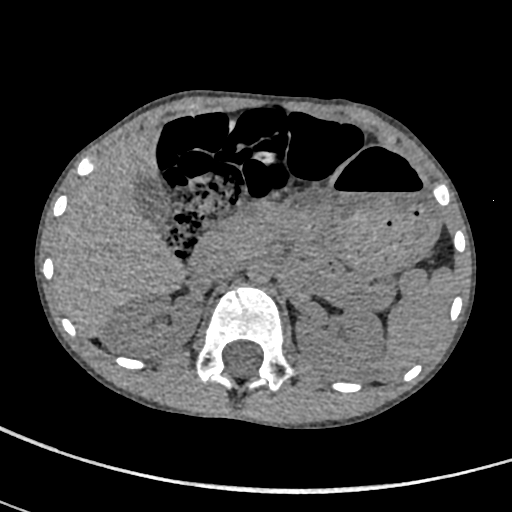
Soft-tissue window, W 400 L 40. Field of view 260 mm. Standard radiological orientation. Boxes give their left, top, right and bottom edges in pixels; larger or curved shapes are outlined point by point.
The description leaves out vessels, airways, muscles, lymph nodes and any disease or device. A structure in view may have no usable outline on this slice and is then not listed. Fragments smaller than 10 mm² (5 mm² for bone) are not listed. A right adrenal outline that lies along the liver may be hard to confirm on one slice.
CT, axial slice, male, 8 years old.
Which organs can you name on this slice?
Spinal canal, liver, spleen, stomach, pancreas, duodenum, small intestine, large intestine, right kidney and left kidney.
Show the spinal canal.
At left=223, top=339, right=262, bottom=376.
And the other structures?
- Liver: outline (148, 127) (157, 128) (150, 149) (154, 171) (143, 173) (133, 181) (130, 202) (163, 248) (181, 265) (184, 279) (173, 292) (145, 293) (119, 305) (91, 339) (81, 334) (72, 322) (58, 288) (55, 252) (60, 222) (79, 187) (110, 148) (124, 136)
- Spleen: outline (443, 266) (451, 269) (454, 286) (437, 337) (407, 371) (391, 381) (379, 381) (386, 358) (389, 315) (401, 297) (401, 273) (412, 267) (424, 268) (429, 281) (434, 271)
- Stomach: outline (373, 143) (392, 147) (414, 161) (429, 184) (441, 217) (440, 232) (420, 260) (400, 271) (382, 275) (355, 271) (324, 249) (294, 248) (286, 241) (282, 229) (284, 207) (291, 198) (325, 191) (339, 168) (361, 148)
- Pancreas: left=236, top=224, right=281, bottom=243
- Duodenum: outline (251, 202) (282, 204) (280, 220) (275, 224) (249, 225) (235, 236) (235, 240) (241, 244) (269, 244) (292, 251) (330, 255) (343, 271) (327, 293) (315, 295) (305, 288) (287, 285) (266, 262) (260, 260) (232, 265) (204, 291) (188, 286) (189, 261) (209, 228) (218, 220) (238, 213)
- Small intestine: outline (272, 103) (282, 104) (287, 109) (285, 123) (288, 141) (281, 160) (268, 163) (251, 156) (234, 164) (214, 158) (205, 149) (193, 147) (182, 152) (173, 166) (156, 171) (152, 148) (164, 122) (187, 114) (247, 109); left=323, top=269, right=397, bottom=312
- Large intestine: outline (291, 110) (354, 122) (363, 129) (366, 141) (327, 179) (295, 187) (274, 199) (246, 202) (233, 213) (215, 220) (202, 233) (184, 264) (163, 245) (156, 233) (167, 224) (171, 214) (170, 198) (159, 174) (174, 167) (180, 155) (192, 149) (203, 150) (215, 160) (235, 166) (250, 158) (269, 165) (281, 162) (288, 150) (287, 114)
- Right kidney: outline (188, 293) (201, 297) (203, 310) (195, 331) (182, 347) (156, 357) (141, 358) (114, 353) (100, 341) (99, 331) (119, 308) (152, 295) (168, 296) (173, 308) (174, 299)
- Left kidney: outline (347, 309) (369, 312) (381, 324) (383, 358) (377, 375) (369, 382) (339, 382) (322, 378) (304, 364) (298, 351) (296, 321) (301, 314) (319, 310) (341, 316)
- Skeleton: left=43, top=259, right=53, bottom=278; left=53, top=196, right=66, bottom=215; left=62, top=319, right=75, bottom=335; left=78, top=158, right=93, bottom=175; left=116, top=357, right=142, bottom=368; outline (241, 287) (262, 291) (277, 310) (282, 338) (281, 354) (292, 374) (276, 389) (268, 389) (262, 384) (250, 386) (261, 379) (259, 369) (264, 360) (262, 347) (251, 339) (237, 338) (222, 348) (223, 368) (219, 375) (229, 382) (229, 386) (210, 376) (204, 381) (198, 373) (197, 362) (206, 343) (206, 332) (214, 311) (228, 292) (235, 292); left=333, top=383, right=360, bottom=392; left=404, top=365, right=420, bottom=380; left=434, top=185, right=448, bottom=205; left=451, top=297, right=461, bottom=319; left=454, top=231, right=464, bottom=251
- Outer skin contour: outline (189, 90) (343, 99) (365, 104) (399, 121) (440, 164) (459, 196) (471, 229) (475, 250) (475, 289) (467, 322) (455, 347) (438, 371) (418, 390) (389, 409) (358, 423) (327, 429) (284, 429) (232, 419) (171, 413) (142, 405) (103, 385) (65, 350) (44, 313) (34, 270) (36, 236) (46, 200) (67, 164) (87, 144) (145, 104)